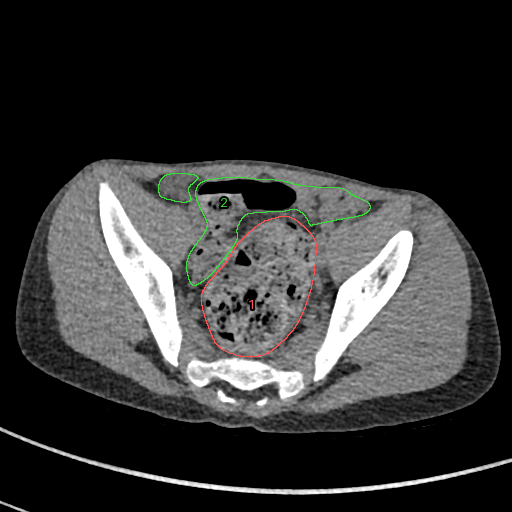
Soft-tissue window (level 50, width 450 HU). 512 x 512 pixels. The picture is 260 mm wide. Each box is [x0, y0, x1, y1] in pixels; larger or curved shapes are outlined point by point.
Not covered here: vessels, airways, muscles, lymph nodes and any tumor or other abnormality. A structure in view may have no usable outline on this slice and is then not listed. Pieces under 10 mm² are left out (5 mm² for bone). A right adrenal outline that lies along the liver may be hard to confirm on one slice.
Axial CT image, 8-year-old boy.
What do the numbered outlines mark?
1: rectum
2: large intestine
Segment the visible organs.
Large intestine: [158, 173, 198, 202]; outline 222,177 275,179 306,186 339,187 367,201 370,208 362,215 312,225 296,209 248,213 237,226 237,239 230,251 207,278 192,285 186,261 207,226 195,190 204,180
Rectum: outline 278,216 294,218 315,240 311,289 297,324 275,348 258,356 235,355 214,342 202,310 201,293 236,244 259,223
Skeleton: outline 102,183 107,184 138,235 172,274 176,318 181,331 177,365 165,358 143,310 109,252 100,219 99,194; outline 234,358 259,362 276,371 299,372 303,386 295,394 282,398 280,396 280,385 277,381 270,381 251,389 242,389 215,375 204,385 198,386 190,381 186,374 188,364 192,360 209,364; [218, 391, 234, 402]; outline 401,230 410,232 412,248 399,285 324,376 315,380 316,354 325,340 341,285 365,267
Outer skin contour: outline 105,159 169,163 210,160 276,162 411,190 428,197 458,227 483,270 500,341 495,379 473,403 438,417 359,431 293,434 168,419 113,403 47,375 26,358 16,335 16,302 26,256 40,217 55,194 81,169